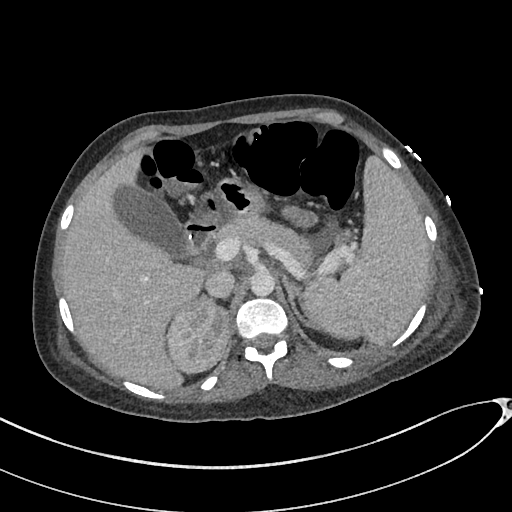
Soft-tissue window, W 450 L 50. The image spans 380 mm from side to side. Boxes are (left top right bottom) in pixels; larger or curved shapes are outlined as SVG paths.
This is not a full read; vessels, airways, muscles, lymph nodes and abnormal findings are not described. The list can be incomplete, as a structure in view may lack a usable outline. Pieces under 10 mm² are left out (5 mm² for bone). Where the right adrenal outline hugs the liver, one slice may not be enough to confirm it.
Transverse CT slice, female aged 15, contrast given.
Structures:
| Label | Position |
|---|---|
| Liver | outline M141 146L144 150L135 178L118 181L109 191L110 213L133 239L157 248L175 264L203 272L198 293L171 315L163 332L165 354L183 377L180 385L167 393L119 379L87 353L79 339L62 285L64 243L77 205L110 166Z |
| Gallbladder | outline M122 182H131L157 196L169 206L181 226L189 252L187 258L175 259L163 249L132 235L117 220L112 211L110 198L114 187Z |
| Large intestine | outline M163 138L184 139L193 146L205 177L203 186L181 197L169 198L142 181L140 172L142 158L155 141Z; outline M283 119H302L333 126L350 132L359 140L361 157L356 187L343 210L333 212L298 196L285 199L270 195L232 164L229 148L239 133L257 124Z |
| Right kidney | outline M202 296H206L226 309L230 324L227 345L219 361L210 368L203 372L184 373L174 365L168 354L166 345L168 326L185 304Z |
| Duodenum | outline M188 219L205 223H215L219 225L207 247L200 255H194L191 253L188 246L182 226L183 223Z |
| Stomach | outline M222 178H239L252 185L268 201L269 210L260 215H240L225 221H204L195 217L193 211L200 196L203 193L213 190Z |
| Pancreas | outline M252 216L272 220L298 233L310 248L313 257L311 265L302 269L282 248L270 242L250 243L233 235L225 237L217 243L214 241L218 230L225 223L237 218Z |
| Spinal canal | outline M260 333H268L274 338V344L271 350L263 352L259 351L254 347L253 339L256 335Z |
| Small intestine | outline M285 204H294L315 212L318 218L317 222L313 226L306 229L292 225L284 220L279 214L280 208Z |
| Left adrenal gland | outline M283 274L289 277L298 286L303 306L316 327L314 329L305 325L294 312L282 281Z |
| Spleen | outline M370 155L386 164L412 195L421 214L428 251L427 277L419 304L402 331L382 345L371 344L361 337L341 339L326 333L312 317L304 297L311 281L317 278L339 280L360 255L364 235L363 174Z |
| Bones | outline M62 298L65 300L70 312L73 326L72 330L66 326L60 313L59 302Z; outline M70 205L73 207L70 222L67 227L62 228V215L67 207Z; outline M125 382L142 386L154 393L160 394L163 397L151 398L137 394L128 389L124 383Z; (201 376 216 390); outline M257 299L271 300L278 304L283 310L287 322L279 333L260 332L253 337H246L240 332L236 321L239 309L245 303Z; outline M282 340L286 343L287 350L284 355L279 357L273 363L270 378L266 375V369L261 362L249 360L245 356V349L247 347H254L257 352L261 355L270 354L274 350V346L279 341Z; outline M335 357L347 358L351 360V363L345 367H336L329 362L331 358Z; outline M385 149L390 150L395 154L400 162L399 167H394L385 158Z; outline M422 306H424L425 309L418 325L409 335L399 343L394 345L393 344L406 331L410 322Z; outline M426 217L430 218L435 226L436 236L433 240L430 239L425 228Z |
| Skin surface | outline M279 94H315L348 102L372 117L417 156L448 199L473 258L481 301L477 321L470 334L450 354L411 375L329 409L281 419L201 423L162 421L120 413L67 388L49 372L38 353L32 323V290L36 255L46 218L77 159L100 134L132 116L165 110H191Z |